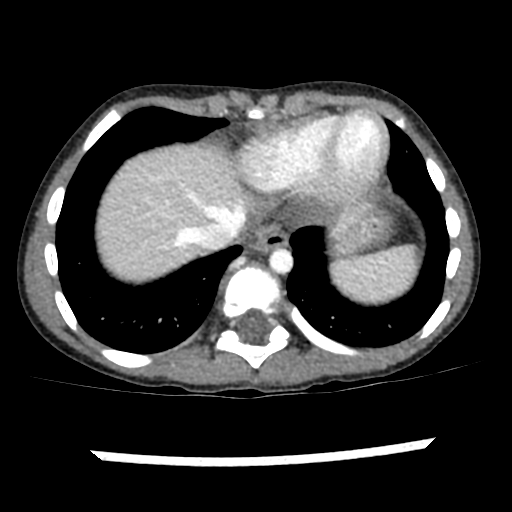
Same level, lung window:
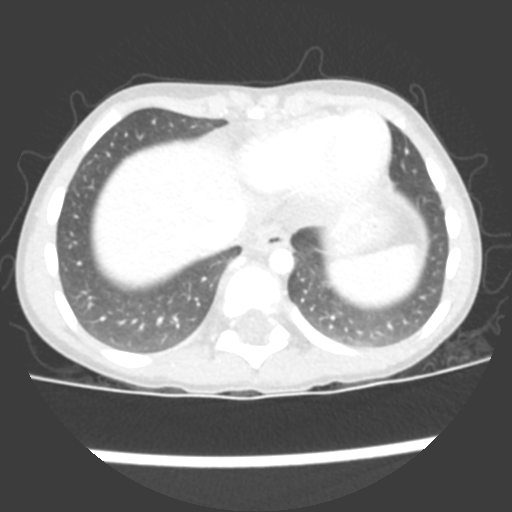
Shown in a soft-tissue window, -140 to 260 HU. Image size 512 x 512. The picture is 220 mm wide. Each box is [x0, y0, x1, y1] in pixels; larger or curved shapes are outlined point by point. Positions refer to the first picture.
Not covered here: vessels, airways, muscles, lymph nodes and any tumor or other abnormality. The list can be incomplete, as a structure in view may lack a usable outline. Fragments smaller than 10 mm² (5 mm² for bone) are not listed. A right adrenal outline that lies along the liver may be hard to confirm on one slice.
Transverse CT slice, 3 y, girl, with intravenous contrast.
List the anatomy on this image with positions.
[{"structure": "vertebral canal", "location": ["[237, 311, 268, 340]"]},
{"structure": "right lung", "location": ["outline 143,108 162,108 193,118 222,120 225,123 198,137 172,139 138,149 121,160 103,184 93,208 91,248 97,269 116,286 137,290 165,282 199,260 234,247 240,250 225,263 213,300 201,322 180,341 157,351 121,349 100,340 82,326 64,293 56,247 56,228 64,197 82,159 113,126"]},
{"structure": "left lung", "location": ["outline 390,123 417,149 443,209 447,256 439,301 418,328 396,341 384,339 385,335 378,329 370,331 367,336 360,329 355,331 356,337 332,334 330,331 334,327 331,323 324,332 304,316 288,294 288,279 296,265 296,250 291,238 299,231 314,230 319,235 321,246 317,251 323,258 325,276 322,283 346,304 360,310 382,310 402,301 416,288 426,264 430,243 426,224 418,210 397,190 389,175 392,157"]},
{"structure": "heart", "location": ["outline 347,109 365,109 377,114 388,135 383,173 375,186 355,203 327,217 304,219 280,213 256,201 240,188 232,172 230,151 241,135 290,118"]},
{"structure": "esophagus", "location": ["[257, 232, 287, 249]"]},
{"structure": "liver", "location": ["outline 219,140 230,143 227,157 235,184 261,209 249,213 239,206 229,209 218,203 208,205 202,211 213,220 212,223 182,227 175,235 178,245 192,244 207,249 150,279 131,281 112,273 100,256 96,217 102,196 116,173 133,158 151,150", "outline 369,196 374,196 377,199 376,203 367,208 339,236 336,238 332,237 328,226 328,220 334,216 341,214"]},
{"structure": "spleen", "location": ["outline 407,244 415,245 417,249 415,277 406,290 387,301 380,303 356,301 342,293 331,278 330,263 335,259 372,254"]},
{"structure": "stomach", "location": ["outline 376,205 386,208 393,217 393,226 389,237 381,243 352,254 341,255 334,252 333,246 336,241 368,209"]},
{"structure": "bone", "location": ["[44, 243, 57, 275]", "[47, 187, 64, 223]", "[55, 292, 76, 329]", "outline 112,110 114,110 118,114 119,118 85,150 84,144 91,131", "[102, 350, 150, 367]", "outline 278,325 288,333 286,344 281,349 270,354 256,368 253,367 242,356 224,349 219,349 216,346 222,333 228,330 233,331 237,335 238,340 243,344 265,346 269,343 269,335 272,330", "[224, 267, 278, 316]", "[248, 109, 263, 118]", "outline 294,308 298,311 303,319 318,333 354,351 355,353 335,353 316,345 304,334 293,320 291,313", "[421, 300, 449, 337]", "[426, 158, 445, 191]", "[446, 207, 460, 237]", "[446, 248, 460, 277]"]},
{"structure": "body surface (skin)", "location": ["outline 326,80 370,85 404,102 433,135 465,190 478,232 479,275 465,314 436,346 408,367 373,379 333,383 285,395 251,391 198,395 114,379 67,356 38,332 25,312 18,290 17,258 22,231 36,192 50,166 69,139 99,107 118,94 151,85 265,88"]}]